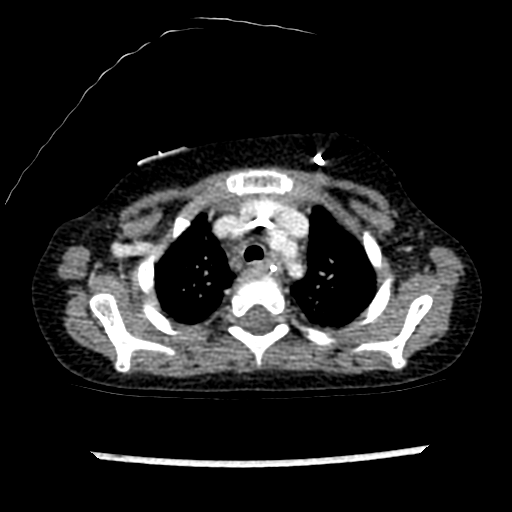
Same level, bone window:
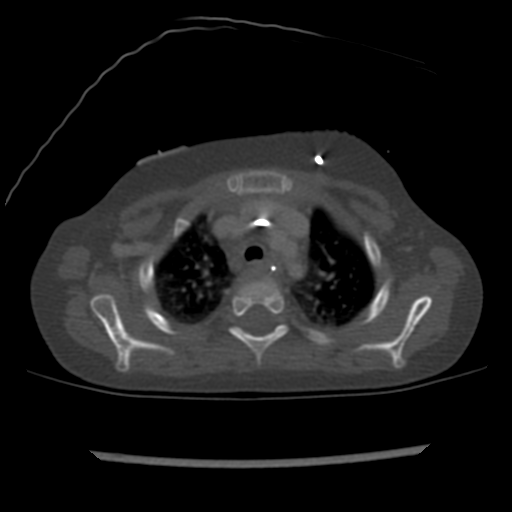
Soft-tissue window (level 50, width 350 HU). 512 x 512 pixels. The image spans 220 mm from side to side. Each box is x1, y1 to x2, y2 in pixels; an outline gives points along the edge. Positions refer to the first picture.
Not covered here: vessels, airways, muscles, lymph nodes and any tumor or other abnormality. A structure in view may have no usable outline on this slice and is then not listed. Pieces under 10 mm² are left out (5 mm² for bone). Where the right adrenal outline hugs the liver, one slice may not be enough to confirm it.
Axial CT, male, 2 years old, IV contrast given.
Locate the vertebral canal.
Outline [254, 306, 260, 306, 264, 308, 271, 316, 271, 325, 265, 331, 254, 332, 246, 326, 246, 315, 249, 310].
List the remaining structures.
- Right lung: outline [200, 216, 204, 217, 200, 225, 203, 239, 210, 243, 216, 242, 225, 256, 229, 275, 219, 292, 217, 305, 204, 317, 187, 320, 175, 316, 162, 305, 156, 268]; area 9.1 cm²
- Esophagus: x1=263 y1=256 x2=281 y2=275
- Left lung: outline [316, 210, 323, 211, 333, 226, 360, 248, 373, 278, 373, 291, 369, 300, 352, 317, 339, 324, 323, 309, 319, 310, 320, 300, 315, 295, 324, 283, 332, 281, 329, 287, 332, 290, 338, 282, 334, 271, 321, 269, 311, 257, 310, 231]; area 8.0 cm²
- Bone: outline [98, 294, 109, 294, 113, 297, 124, 327, 131, 336, 169, 348, 173, 353, 170, 354, 165, 351, 143, 348, 134, 349, 129, 357, 129, 367, 124, 371, 118, 369, 116, 365, 118, 360, 116, 348, 90, 305, 90, 300]; x1=137 y1=256 x2=154 y2=291; x1=144 y1=305 x2=175 y2=334; x1=173 y1=217 x2=189 y2=236; outline [250, 170, 263, 170, 269, 172, 272, 171, 285, 175, 292, 182, 291, 188, 283, 193, 275, 191, 267, 193, 236, 193, 228, 188, 227, 181, 231, 176, 239, 173, 245, 173]; outline [280, 324, 284, 324, 287, 327, 287, 331, 281, 337, 271, 343, 262, 352, 259, 363, 256, 358, 256, 354, 229, 331, 229, 328, 236, 326, 254, 336, 263, 336, 272, 332]; outline [266, 277, 270, 278, 279, 290, 283, 298, 283, 309, 279, 313, 274, 314, 261, 303, 254, 303, 242, 315, 237, 316, 233, 312, 233, 298, 238, 294, 239, 290, 245, 284, 255, 281, 261, 281]; x1=301 y1=327 x2=331 y2=344; outline [422, 295, 428, 295, 432, 299, 432, 302, 429, 309, 414, 326, 413, 330, 404, 342, 401, 353, 401, 357, 404, 363, 400, 367, 394, 366, 391, 356, 386, 351, 379, 349, 357, 349, 362, 344, 390, 341, 397, 337, 404, 326, 412, 302]; x1=363 y1=233 x2=381 y2=266; x1=363 y1=279 x2=389 y2=323
- Body surface (skin): outline [313, 131, 343, 133, 369, 146, 388, 164, 414, 202, 455, 238, 471, 258, 481, 288, 479, 316, 467, 345, 450, 366, 410, 383, 369, 389, 192, 393, 107, 387, 78, 377, 59, 362, 40, 330, 31, 295, 37, 264, 59, 227, 92, 207, 134, 166, 154, 154, 219, 140]